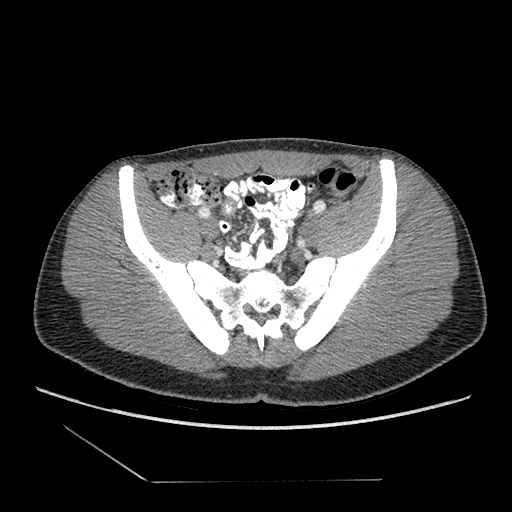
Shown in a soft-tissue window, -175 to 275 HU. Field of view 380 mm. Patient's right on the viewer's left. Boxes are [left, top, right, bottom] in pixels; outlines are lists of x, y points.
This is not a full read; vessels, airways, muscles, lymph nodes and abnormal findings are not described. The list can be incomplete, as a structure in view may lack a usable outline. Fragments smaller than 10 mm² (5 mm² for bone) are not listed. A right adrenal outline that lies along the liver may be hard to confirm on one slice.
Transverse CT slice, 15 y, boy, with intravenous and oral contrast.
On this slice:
[{"structure": "large intestine", "location": ["[154, 166, 222, 209]", "[316, 166, 358, 197]"], "area": "18.5 cm²"},
{"structure": "small intestine", "location": ["outline 260,172 311,181 316,191 280,255 260,269 241,271 226,264 221,246 243,233 246,218 241,213 234,214 229,220 229,231 221,231 217,223 220,202 230,180"], "area": "36.6 cm²"},
{"structure": "bones", "location": ["outline 382,159 391,160 396,177 394,238 338,320 306,350 300,349 294,341 299,328 292,328 286,322 280,326 281,337 263,336 262,349 257,338 245,333 238,323 225,330 229,345 223,354 210,350 187,326 167,294 160,291 154,275 125,241 119,172 128,165 133,169 134,199 140,225 150,244 162,257 186,265 194,260 205,262 237,284 247,273 264,270 277,276 286,286 293,286 312,260 326,255 337,259 363,247 371,237 380,212 382,183 379,166 with a hole 201,296 204,299 210,299 216,307 222,310 221,318 224,326 222,328 200,299 with a hole 320,296 322,299 318,306 301,327 303,312 with a hole 246,302 261,312 278,303 281,307 279,317 267,320 260,327 243,312 242,306"]},
{"structure": "skin surface", "location": ["outline 248,138 311,138 384,148 401,154 428,173 458,209 473,245 486,302 485,327 477,341 432,372 396,391 349,405 304,407 165,397 108,381 51,352 36,333 34,296 50,238 79,192 103,168 121,158"]}]